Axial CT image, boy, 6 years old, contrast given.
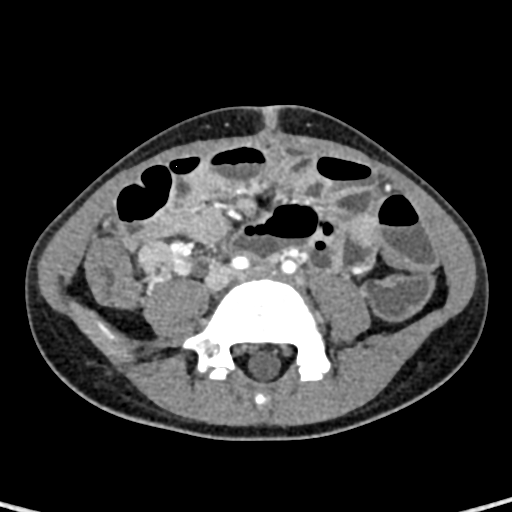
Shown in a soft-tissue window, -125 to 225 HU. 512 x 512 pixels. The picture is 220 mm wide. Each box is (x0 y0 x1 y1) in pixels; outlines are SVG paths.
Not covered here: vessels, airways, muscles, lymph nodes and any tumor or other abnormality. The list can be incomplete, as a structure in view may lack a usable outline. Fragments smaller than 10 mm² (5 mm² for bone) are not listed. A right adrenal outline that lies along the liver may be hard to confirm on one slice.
On this slice:
Small bowel: outline M237 145L281 149L295 154L345 157L369 164L380 187L375 211L377 251L373 258L346 270L316 272L310 269L306 254L299 248L289 249L262 262L244 255L224 254L207 243L174 234L159 241L167 245L172 255L188 258L192 263L191 269L183 274L163 273L157 269L152 273L145 272L138 252L128 249L118 227L115 211L117 192L151 164Z with a hole M264 186L274 191L275 202L267 214L255 218L251 196Z
Large bowel: outline M104 237H114L121 241L126 248L134 276L140 286L139 298L141 303L137 308L124 309L103 305L91 293L85 272L86 254L94 241Z; (253 189 274 216); outline M393 192H402L411 200L437 253V264L432 273L433 290L429 298L410 316L396 322L376 314L363 288L368 280L409 273L388 264L379 249L377 211L384 198Z
Bone: outline M264 280L290 286L313 318L329 362L328 370L320 379H301L300 366L296 361L298 348L293 343H233L229 353L234 366L225 369L222 379L210 377L215 369L213 366L208 365L200 371L198 352L184 346L187 339L207 327L232 289L245 282Z; (256 394 264 403)
Body surface (skin): outline M257 105L304 106L341 120L399 159L455 209L474 234L487 269V312L473 350L450 378L419 400L375 421L322 437L285 441L210 439L130 421L93 405L55 374L33 338L25 304V274L37 239L89 184L151 137L204 112Z